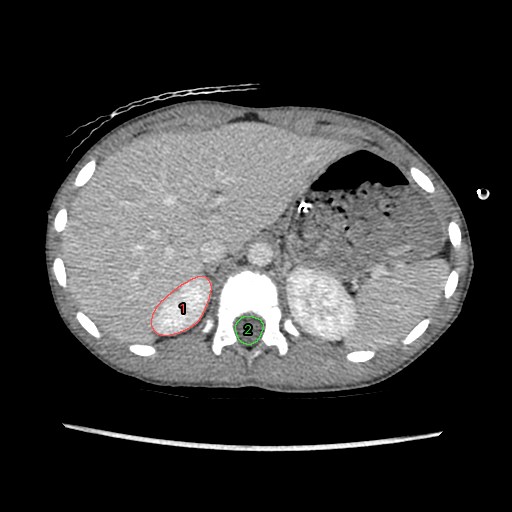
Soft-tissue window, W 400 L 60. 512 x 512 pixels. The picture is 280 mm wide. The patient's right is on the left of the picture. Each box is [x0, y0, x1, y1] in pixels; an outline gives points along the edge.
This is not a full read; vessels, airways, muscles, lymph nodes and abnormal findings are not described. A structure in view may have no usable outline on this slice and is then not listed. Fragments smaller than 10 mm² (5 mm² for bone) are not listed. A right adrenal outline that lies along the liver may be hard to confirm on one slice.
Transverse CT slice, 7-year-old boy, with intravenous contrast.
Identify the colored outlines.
1: right kidney
2: spinal canal
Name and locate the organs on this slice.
| Organ or tissue | Where |
|---|---|
| Spinal canal | [235, 316, 263, 344] |
| Liver | outline 250,122 355,147 335,154 320,165 284,208 238,250 164,294 148,317 155,341 126,341 104,331 72,295 62,253 68,216 92,174 119,148 145,134 |
| Spleen | outline 435,259 443,259 448,263 448,274 438,299 420,321 404,335 382,347 345,347 344,340 353,332 358,321 356,293 369,276 |
| Stomach | outline 355,148 369,148 385,155 413,179 441,217 446,232 443,245 421,259 356,273 328,273 287,262 276,247 277,230 283,215 299,191 327,162 |
| Right kidney | [151, 276, 211, 335] |
| Left kidney | outline 297,267 326,274 338,281 347,291 355,306 356,320 346,337 337,340 321,339 303,330 296,322 288,304 287,278 289,273 |
| Bones | [53, 258, 66, 287]; [54, 209, 66, 231]; [75, 160, 95, 186]; [77, 312, 99, 337]; [130, 344, 154, 356]; outline 244,270 260,275 264,274 275,286 276,305 281,314 278,330 287,344 287,350 283,354 276,345 267,345 264,342 262,336 265,331 265,320 251,310 234,318 232,328 236,340 232,344 224,345 218,354 212,348 218,327 221,291 230,276; [284, 319, 298, 335]; [347, 351, 373, 362]; [403, 320, 428, 343]; [411, 168, 434, 192]; [444, 271, 458, 297]; [448, 222, 460, 246] |
| Skin surface | outline 191,97 209,97 256,107 330,108 374,120 405,139 448,186 459,204 469,233 473,257 471,280 463,305 445,332 409,365 380,383 322,393 158,386 112,369 84,347 62,320 50,289 45,259 50,204 75,163 104,132 142,110 |